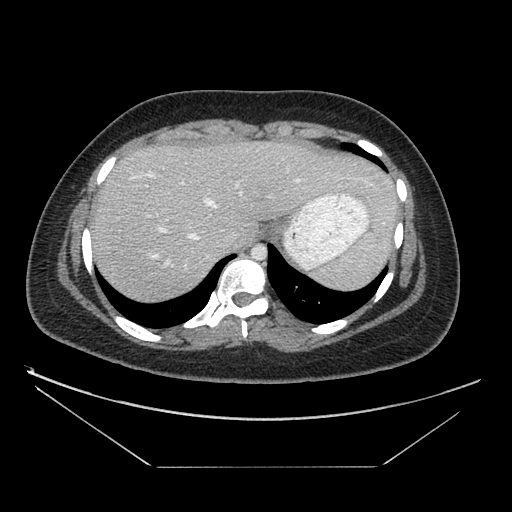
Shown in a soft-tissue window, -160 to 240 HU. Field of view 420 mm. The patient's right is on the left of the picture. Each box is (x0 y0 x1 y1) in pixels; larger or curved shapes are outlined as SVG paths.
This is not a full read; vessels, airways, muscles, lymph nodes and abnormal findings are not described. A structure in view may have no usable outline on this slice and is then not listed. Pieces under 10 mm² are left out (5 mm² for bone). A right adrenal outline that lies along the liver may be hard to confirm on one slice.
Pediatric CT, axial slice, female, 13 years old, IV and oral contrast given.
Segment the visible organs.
- Liver: outline M258 140L296 144L321 154L344 153L380 168L391 178L397 196L393 234L390 236L372 227L370 208L362 197L348 191L330 190L306 200L289 213L258 221V234L251 244L221 257L194 287L184 293L156 302H142L124 295L108 282L94 258L91 226L100 190L120 159L154 143L198 147Z
- Right lung: outline M224 259L227 261L219 272L217 282L209 294L207 302L193 316L167 327H148L129 319L110 302L99 282V279L102 278L116 292L134 302L159 304L191 292Z
- Spinal canal: (234 292 250 305)
- Esophagus: (260 220 280 239)
- Left lung: outline M269 246H272L293 269L329 290L354 292L366 287L379 276H382V279L375 292L350 313L325 323L306 321L297 317L285 305L268 278Z; outline M347 144H354L358 146L370 155L371 158L359 155L350 149L346 148Z
- Stomach: outline M330 192L348 193L362 200L369 211L370 225L336 256L313 269L303 270L283 249L282 227L289 215L299 207Z
- Spleen: outline M368 232H379L386 235L392 246L386 263L369 282L356 289L339 290L328 287L309 275L310 272L346 251Z
- Bones: (82 230 92 271); outline M111 158H115L113 166L104 179L98 183L97 175L99 171L102 166Z; outline M118 317H121L142 327L152 334L158 336L159 339L155 341H150L137 338L119 326L116 321Z; outline M242 259L251 260L262 269L264 274L262 290L256 294L247 291H237L231 296V300L240 308L262 298L267 303L266 310L261 314H252L245 317L232 313L226 314L213 327L206 323L195 327H186L185 324L206 306L212 293L215 292L216 294L218 292L221 277L226 268L232 262Z; (241 321 247 337); (313 320 345 334); outline M360 140H364L374 145L381 152V155H376L364 149L358 143Z; outline M389 273L392 274L390 284L384 293L377 300H375L378 288L384 278Z; (394 223 403 247); (396 179 406 200)
- Skin surface: outline M186 90L330 92L374 108L406 134L439 186L459 258L457 308L446 334L430 352L408 365L351 379L293 385L200 383L159 377L103 361L59 343L37 326L26 299V270L36 227L57 183L90 141L118 116L151 98Z